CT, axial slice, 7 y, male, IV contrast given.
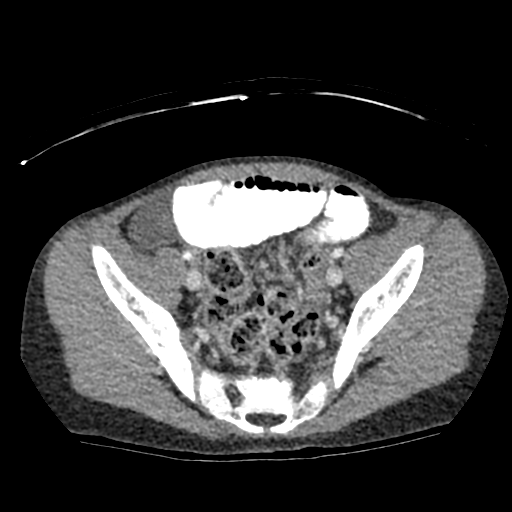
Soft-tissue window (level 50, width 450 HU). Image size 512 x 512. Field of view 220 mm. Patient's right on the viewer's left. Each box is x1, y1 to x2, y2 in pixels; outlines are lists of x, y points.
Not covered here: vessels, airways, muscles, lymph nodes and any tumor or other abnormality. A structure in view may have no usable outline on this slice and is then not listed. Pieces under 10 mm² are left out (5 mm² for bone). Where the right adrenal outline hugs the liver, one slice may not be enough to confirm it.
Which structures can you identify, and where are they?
[{"structure": "small intestine", "location": ["outline [260, 173, 295, 180, 338, 182, 353, 187, 368, 207, 370, 223, 367, 231, 336, 244, 306, 242, 290, 232, 249, 246, 208, 248, 196, 247, 182, 236, 171, 209, 177, 187]"], "area": "22.1 cm²"},
{"structure": "large intestine", "location": ["outline [312, 246, 327, 247, 331, 254, 323, 274, 327, 296, 308, 356, 302, 362, 290, 365, 277, 364, 268, 355, 255, 364, 233, 362, 210, 334, 202, 318, 205, 296, 200, 254, 221, 248, 237, 251, 252, 283, 264, 288, 277, 284, 288, 272, 303, 282, 298, 263]"], "area": "20.7 cm²"},
{"structure": "bones", "location": ["outline [96, 245, 108, 252, 134, 286, 173, 318, 179, 330, 179, 341, 191, 364, 194, 400, 180, 390, 159, 358, 107, 295, 93, 262, 92, 247]", "outline [204, 371, 224, 381, 223, 393, 233, 409, 239, 407, 245, 399, 236, 381, 253, 376, 258, 379, 274, 377, 280, 382, 285, 380, 290, 383, 289, 396, 296, 405, 320, 381, 325, 384, 327, 391, 323, 404, 316, 414, 285, 433, 270, 430, 285, 421, 287, 416, 284, 413, 248, 412, 244, 416, 245, 420, 263, 429, 255, 433, 218, 418, 203, 404, 198, 388, 199, 378]", "outline [415, 245, 423, 248, 423, 260, 412, 292, 358, 353, 350, 372, 336, 388, 333, 380, 334, 365, 342, 336, 355, 305, 363, 293, 387, 273, 404, 251]"]},
{"structure": "skin surface", "location": ["outline [272, 156, 329, 164, 392, 194, 442, 205, 462, 217, 481, 236, 501, 270, 510, 298, 490, 356, 462, 405, 444, 423, 418, 433, 350, 447, 278, 453, 217, 456, 175, 452, 93, 437, 70, 428, 37, 387, 21, 349, 27, 286, 45, 244, 74, 217, 182, 169, 225, 158]"]}]